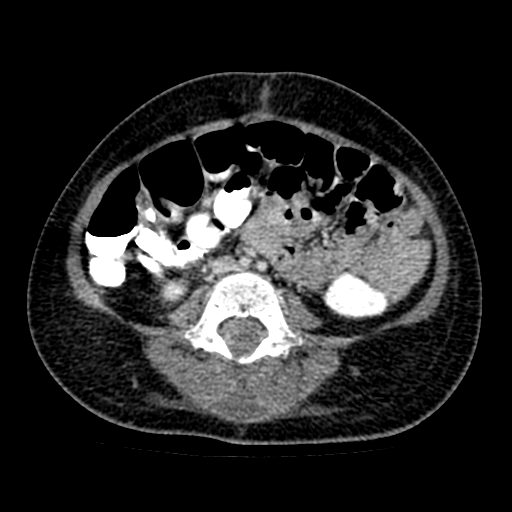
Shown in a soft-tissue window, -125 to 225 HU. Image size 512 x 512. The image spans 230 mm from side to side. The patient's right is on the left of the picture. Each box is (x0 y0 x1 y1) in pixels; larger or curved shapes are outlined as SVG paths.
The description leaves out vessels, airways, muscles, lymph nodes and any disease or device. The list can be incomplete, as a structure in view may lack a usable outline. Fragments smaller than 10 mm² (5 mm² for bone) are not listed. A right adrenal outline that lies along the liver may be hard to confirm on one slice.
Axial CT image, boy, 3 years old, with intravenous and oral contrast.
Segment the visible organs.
The large intestine is at outline M235 123H241L246 134L244 161L234 166L221 181H207L201 199L185 210L179 220L166 221L156 214L155 223H145L133 237V245L154 260L160 266V272L155 274L138 261H131L120 285L104 287L94 281L88 272L92 254L84 234L96 201L112 179L127 165L137 167L144 154L168 141Z; outline M344 272L354 274L380 291L387 299V307L385 310L377 316L362 318L347 315L329 307L324 301V292L329 283L337 275Z. Small intestine at outline M261 119L282 121L353 146L378 160L395 177L419 210L425 223L420 235L430 241L432 248L428 268L409 294L393 303L373 283L346 269L318 291H304L288 281L236 233L199 259L179 267L155 260L134 243L145 225H155L160 221L169 224L179 222L185 213L202 201L209 184L223 183L235 168L243 165L249 154L246 125Z. The right kidney is at outline M172 278H181L187 281V291L185 295L176 303L165 304L162 302L160 298V289L166 282Z. Bones at outline M234 274L261 275L274 289L287 328L303 340L299 347L292 346L289 349L286 360L266 354L250 362L239 361L249 357L269 334L261 320L249 313L245 316L230 315L216 326V333L224 341L231 354L230 358L216 351L196 347L186 336L202 318L217 284Z. Skin surface at outline M228 71L303 72L328 78L358 92L407 128L429 152L449 182L467 220L479 263L482 286L479 335L472 359L457 387L439 408L410 429L359 444L277 447L239 446L198 437L145 433L111 423L83 407L56 382L40 359L28 325V278L42 228L64 187L95 146L146 101L186 80Z.